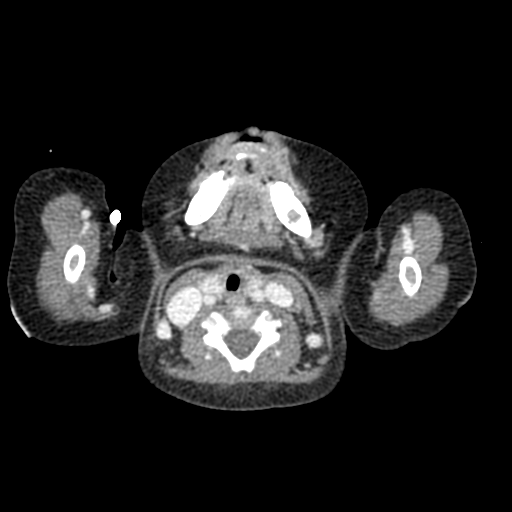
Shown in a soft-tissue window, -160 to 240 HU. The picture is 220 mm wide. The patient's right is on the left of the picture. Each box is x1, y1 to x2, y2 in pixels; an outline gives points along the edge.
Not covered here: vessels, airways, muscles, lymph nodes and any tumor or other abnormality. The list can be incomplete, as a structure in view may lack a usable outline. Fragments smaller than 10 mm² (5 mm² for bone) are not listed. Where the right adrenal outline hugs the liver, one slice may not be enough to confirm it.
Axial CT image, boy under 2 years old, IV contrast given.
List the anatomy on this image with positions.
| Structure | Location |
|---|---|
| Spinal canal | x1=226 y1=330 x2=256 y2=356 |
| Bones | x1=63 y1=245 x2=85 y2=282; outline [220, 170, 224, 172, 222, 178, 224, 180, 235, 176, 236, 178, 234, 183, 230, 186, 217, 209, 209, 218, 196, 225, 187, 223, 185, 220, 185, 214, 192, 198, 199, 189, 199, 185, 211, 174]; outline [265, 310, 268, 312, 270, 320, 278, 320, 280, 322, 281, 324, 275, 328, 275, 331, 279, 334, 279, 338, 258, 355, 254, 361, 253, 368, 250, 371, 245, 369, 234, 371, 227, 358, 218, 349, 209, 346, 204, 342, 203, 337, 208, 330, 202, 326, 202, 323, 208, 319, 211, 320, 212, 318, 210, 315, 213, 312, 216, 312, 221, 315, 229, 326, 229, 329, 222, 335, 222, 340, 227, 348, 238, 359, 242, 360, 246, 358, 254, 350, 260, 340, 261, 333, 253, 329, 252, 326]; outline [277, 181, 285, 182, 292, 189, 294, 195, 305, 209, 311, 229, 311, 233, 307, 238, 289, 229, 277, 217, 272, 203, 269, 200, 270, 192, 268, 189, 269, 183, 275, 183]; x1=399 y1=256 x2=421 y2=295 |
| Skin surface | outline [262, 132, 291, 136, 332, 153, 353, 171, 376, 207, 417, 188, 439, 190, 456, 202, 471, 238, 475, 280, 468, 299, 444, 328, 430, 337, 397, 348, 354, 346, 346, 356, 335, 385, 314, 401, 284, 408, 232, 411, 195, 405, 160, 390, 146, 377, 134, 350, 124, 342, 57, 345, 36, 339, 20, 326, 10, 306, 6, 276, 13, 244, 15, 202, 20, 188, 30, 176, 52, 167, 88, 172, 101, 183, 117, 213, 130, 220, 139, 209, 152, 175, 172, 154, 192, 143, 221, 134] |